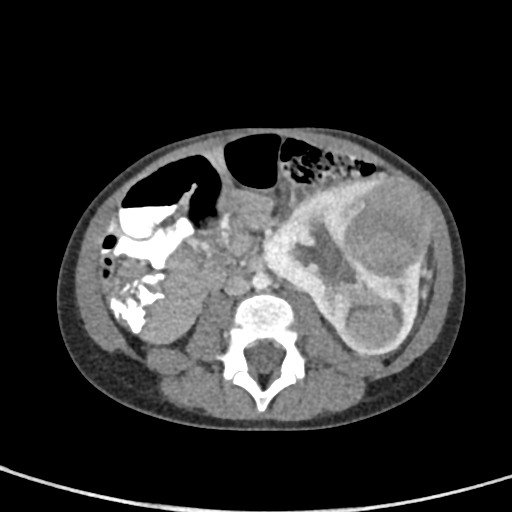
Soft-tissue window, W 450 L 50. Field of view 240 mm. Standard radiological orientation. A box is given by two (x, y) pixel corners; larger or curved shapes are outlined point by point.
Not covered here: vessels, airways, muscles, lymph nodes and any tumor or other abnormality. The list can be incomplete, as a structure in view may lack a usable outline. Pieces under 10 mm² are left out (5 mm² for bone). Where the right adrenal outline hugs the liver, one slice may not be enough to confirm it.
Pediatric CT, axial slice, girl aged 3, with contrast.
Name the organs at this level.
Small intestine, large intestine and left kidney.
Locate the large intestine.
Outline (107, 232) (111, 232) (118, 238) (112, 251) (115, 257) (122, 254) (130, 259) (136, 259) (141, 266) (165, 275) (161, 281) (165, 297) (149, 307) (144, 325) (137, 334) (126, 330) (116, 320) (99, 286) (99, 248) (102, 237); outline (259, 132) (292, 136) (365, 158) (373, 162) (376, 171) (366, 178) (333, 185) (295, 186) (283, 179) (272, 191) (251, 192) (231, 178) (224, 163) (223, 149) (230, 140); about 22.6 cm² on this slice.
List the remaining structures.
- Small intestine: outline (214, 146) (221, 146) (223, 165) (231, 181) (245, 192) (265, 196) (272, 201) (271, 217) (264, 228) (254, 232) (250, 248) (240, 256) (230, 251) (232, 230) (228, 211) (219, 214) (222, 248) (216, 248) (200, 237) (183, 239) (183, 243) (201, 258) (222, 263) (229, 275) (224, 284) (216, 285) (207, 292) (201, 313) (180, 338) (166, 345) (150, 343) (140, 334) (150, 308) (167, 297) (163, 284) (167, 275) (153, 268) (147, 259) (130, 257) (123, 252) (115, 255) (120, 238) (107, 227) (122, 196) (133, 182) (165, 162); about 36.0 cm² on this slice
- Left kidney: outline (388, 176) (404, 180) (419, 194) (430, 213) (431, 232) (420, 264) (419, 301) (413, 325) (397, 349) (385, 355) (369, 356) (346, 344) (308, 293) (269, 268) (262, 245) (287, 213) (301, 201) (334, 186); about 45.3 cm² on this slice
- Skeleton: outline (259, 295) (274, 296) (289, 305) (292, 321) (286, 329) (296, 334) (293, 344) (303, 359) (304, 373) (294, 383) (277, 392) (262, 411) (245, 388) (235, 384) (232, 378) (224, 377) (225, 364) (219, 357) (225, 355) (230, 348) (231, 330) (241, 327) (235, 321) (238, 307) (244, 300) with a hole (264, 337) (274, 338) (287, 352) (281, 366) (281, 375) (262, 392) (247, 373) (243, 349) (256, 338)
- Outer skin contour: outline (290, 128) (331, 128) (372, 140) (416, 168) (445, 200) (461, 240) (465, 299) (457, 336) (437, 374) (418, 393) (376, 415) (344, 425) (301, 431) (193, 427) (147, 415) (103, 393) (72, 360) (62, 337) (56, 309) (60, 266) (84, 211) (115, 178) (165, 146) (219, 130)